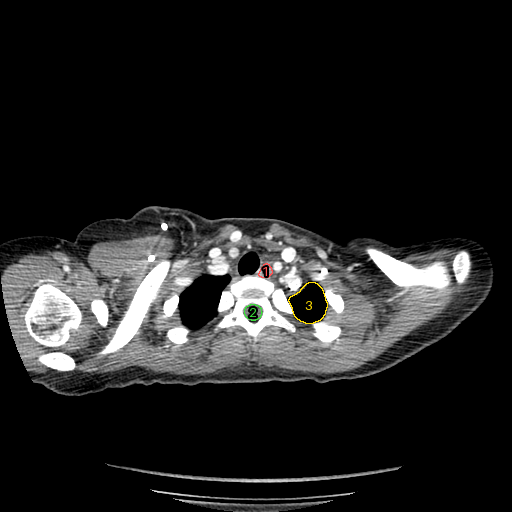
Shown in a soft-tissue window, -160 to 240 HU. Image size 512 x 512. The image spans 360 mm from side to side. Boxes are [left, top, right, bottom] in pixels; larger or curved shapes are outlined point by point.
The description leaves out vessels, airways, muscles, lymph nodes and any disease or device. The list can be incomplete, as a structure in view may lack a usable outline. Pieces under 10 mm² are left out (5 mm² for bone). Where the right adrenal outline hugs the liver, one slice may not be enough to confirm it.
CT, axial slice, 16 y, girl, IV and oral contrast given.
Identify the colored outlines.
1: esophagus
2: vertebral canal
3: left lung
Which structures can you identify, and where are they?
Vertebral canal at [244, 304, 262, 320]. Right lung: [180, 276, 229, 328]. Left lung: [288, 282, 327, 323]. The esophagus is at [258, 263, 272, 277]. The bone is at outline 44,284 50,284 62,291 76,305 81,314 78,327 71,331 67,340 60,345 45,345 38,342 30,334 26,326 25,314 35,292; [40, 352, 74, 369]; [92, 300, 107, 324]; outline 167,260 173,262 174,269 163,278 157,289 157,294 149,305 137,332 126,344 115,350 106,351 106,348 111,342 130,306 138,286 150,272 159,264; [164, 296, 178, 317]; [168, 327, 186, 344]; outline 247,276 261,277 269,281 277,290 284,294 291,311 289,313 281,311 280,314 293,326 294,329 292,331 284,327 266,325 261,329 259,335 254,337 239,325 228,327 220,325 224,317 233,309 232,306 225,311 219,309 222,294 228,291 234,283 with a hole 249,286 260,287 272,300 270,301 267,298 244,300 240,298 238,296 241,291 with a hole 249,303 259,304 263,309 261,317 255,323 251,323 242,311; [315, 322, 339, 343]; [326, 290, 343, 313]; outline 371,250 376,250 386,254 417,270 425,270 435,264 440,263 445,268 448,283 442,288 437,288 426,284 411,286 399,285 392,281 377,265 370,255; [453, 252, 469, 281]. Body surface (skin): outline 151,206 183,209 208,218 281,220 341,243 370,238 403,246 443,238 464,238 477,243 487,253 492,266 491,287 482,303 444,337 395,365 364,377 333,381 149,383 83,395 65,395 43,386 29,373 10,327 1,296 1,242 27,236 72,238 90,224 124,218.